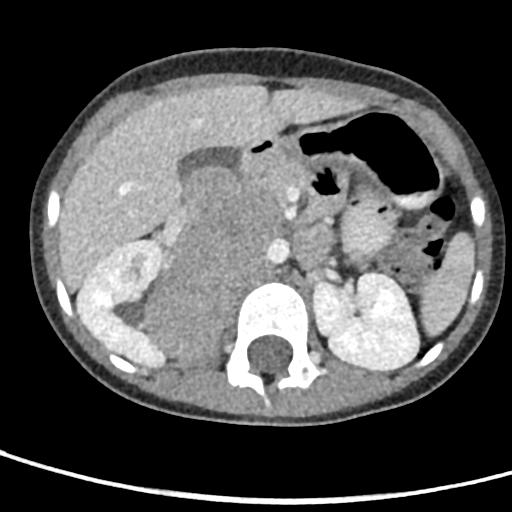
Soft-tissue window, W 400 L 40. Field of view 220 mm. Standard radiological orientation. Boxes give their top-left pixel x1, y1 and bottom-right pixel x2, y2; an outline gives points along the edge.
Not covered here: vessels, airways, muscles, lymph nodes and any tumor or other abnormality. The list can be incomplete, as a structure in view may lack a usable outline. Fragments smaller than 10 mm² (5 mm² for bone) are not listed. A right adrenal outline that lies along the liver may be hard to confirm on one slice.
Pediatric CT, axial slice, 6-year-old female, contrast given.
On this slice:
Spinal canal: x1=248 y1=337 x2=292 y2=370
Liver: outline [232, 85, 257, 86, 266, 89, 268, 95, 285, 89, 312, 90, 352, 98, 365, 105, 315, 121, 289, 123, 275, 132, 242, 143, 208, 143, 183, 150, 175, 159, 182, 194, 172, 214, 156, 228, 107, 251, 70, 293, 61, 264, 61, 219, 68, 188, 86, 158, 115, 126, 139, 108, 183, 92]; 40.0 cm²
Gallbladder: x1=177 y1=144 x2=242 y2=171; 2.6 cm²
Spleen: outline [459, 232, 468, 233, 474, 247, 474, 263, 467, 292, 459, 311, 449, 324, 439, 333, 429, 335, 422, 320, 422, 289, 425, 281, 442, 265, 449, 242]; 6.3 cm²
Stomach: outline [368, 110, 386, 110, 401, 115, 430, 146, 443, 175, 441, 190, 431, 202, 417, 208, 404, 207, 392, 199, 362, 166, 339, 159, 305, 158, 297, 152, 294, 138, 298, 133, 335, 124]; 15.1 cm²
Pancreas: x1=250 y1=154 x2=307 y2=195; 3.0 cm²
Duodenum: outline [267, 136, 276, 136, 284, 139, 286, 143, 286, 149, 280, 152, 275, 152, 262, 156, 250, 165, 245, 165, 243, 156, 246, 146, 253, 140]; 1.5 cm²
Small intestine: outline [317, 162, 336, 164, 348, 170, 348, 198, 356, 178, 361, 175, 371, 181, 401, 213, 401, 219, 389, 241, 360, 265, 353, 265, 344, 252, 340, 231, 341, 211, 309, 223, 298, 223, 306, 204, 309, 172]; 10.9 cm²
Large intestine: outline [444, 194, 450, 194, 457, 202, 455, 215, 446, 231, 445, 250, 438, 267, 425, 277, 420, 290, 412, 293, 392, 275, 380, 270, 377, 261, 391, 246, 398, 232, 413, 226, 430, 205]; 7.4 cm²
Right kidney: outline [142, 240, 153, 241, 160, 248, 157, 273, 144, 289, 116, 304, 112, 312, 125, 324, 142, 332, 160, 349, 165, 364, 158, 368, 138, 364, 107, 347, 86, 327, 76, 304, 82, 282, 100, 260, 122, 245]; 11.8 cm²
Left kidney: outline [366, 273, 381, 274, 393, 280, 411, 309, 419, 346, 414, 357, 396, 369, 367, 369, 338, 357, 316, 323, 313, 308, 316, 284, 327, 282, 338, 287, 349, 310, 359, 316, 356, 286]; 13.9 cm²
Bones: x1=48 y1=192 x2=59 y2=225; x1=57 y1=280 x2=71 y2=314; x1=110 y1=355 x2=135 y2=372; outline [271, 283, 288, 286, 301, 298, 307, 317, 306, 351, 320, 373, 307, 387, 297, 385, 280, 388, 279, 382, 290, 376, 288, 367, 293, 358, 292, 345, 284, 337, 273, 333, 260, 335, 248, 344, 246, 356, 248, 372, 261, 380, 261, 394, 249, 386, 232, 385, 228, 380, 227, 365, 238, 337, 238, 320, 245, 299, 254, 290]; x1=419 y1=344 x2=441 y2=365; x1=471 y1=198 x2=484 y2=224; x1=472 y1=272 x2=482 y2=301
Skin surface: outline [252, 46, 287, 47, 330, 54, 390, 70, 413, 80, 434, 94, 454, 115, 475, 143, 490, 172, 510, 238, 509, 263, 499, 304, 485, 336, 464, 364, 445, 382, 415, 401, 340, 423, 292, 428, 225, 424, 170, 415, 132, 402, 93, 377, 69, 352, 43, 311, 30, 261, 30, 205, 40, 170, 73, 119, 104, 87, 141, 64, 191, 50]